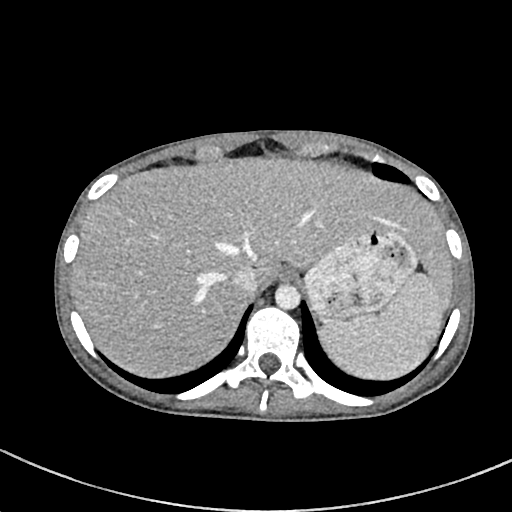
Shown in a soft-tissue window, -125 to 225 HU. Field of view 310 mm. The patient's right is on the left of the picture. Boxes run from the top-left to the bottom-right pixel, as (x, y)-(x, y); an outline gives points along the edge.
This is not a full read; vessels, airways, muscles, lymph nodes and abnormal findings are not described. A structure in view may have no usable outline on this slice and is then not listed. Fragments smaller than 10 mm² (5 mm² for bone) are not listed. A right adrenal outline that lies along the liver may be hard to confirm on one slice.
Transverse CT slice, female, 15 years old, contrast given.
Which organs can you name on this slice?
Spinal canal, right lung, left lung, esophagus, liver, spleen and stomach.
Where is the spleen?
Outline (417, 273) (430, 279) (441, 310) (439, 334) (427, 355) (407, 372) (384, 379) (360, 377) (338, 366) (322, 346) (320, 328) (333, 322) (381, 312).
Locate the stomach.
Outline (378, 229) (399, 232) (410, 241) (417, 257) (414, 271) (378, 312) (319, 322) (309, 302) (304, 282) (306, 272) (324, 251) (342, 239).
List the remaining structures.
- Spinal canal: (259, 354)-(279, 373)
- Right lung: outline (242, 323) (243, 336) (241, 338) (241, 342) (235, 354) (227, 364) (210, 377) (184, 391) (178, 391) (176, 393) (162, 393) (159, 391) (153, 391) (126, 378) (121, 373) (122, 371) (146, 380) (167, 380) (169, 378) (177, 378) (179, 376) (191, 374) (215, 360) (230, 345)
- Left lung: outline (304, 306) (307, 308) (311, 317) (321, 351) (339, 371) (352, 378) (371, 382) (389, 382) (412, 373) (411, 377) (398, 387) (377, 395) (359, 395) (345, 391) (329, 383) (313, 369) (304, 351) (304, 334) (302, 331) (302, 309); (373, 164)-(407, 181)
- Esophagus: (279, 267)-(299, 282)
- Liver: outline (242, 158) (341, 163) (365, 170) (381, 181) (416, 191) (434, 211) (445, 232) (450, 266) (447, 307) (442, 305) (422, 258) (405, 234) (388, 228) (361, 229) (328, 246) (305, 271) (295, 265) (281, 267) (246, 306) (225, 345) (202, 364) (174, 375) (145, 377) (115, 363) (97, 347) (70, 296) (68, 277) (78, 253) (87, 212) (97, 200) (134, 174) (167, 166) (214, 164)
- Bones: (64, 235)-(78, 262); outline (72, 312) (75, 312) (81, 318) (91, 340) (93, 352) (95, 354) (94, 356) (83, 346) (78, 338) (71, 322); outline (111, 174) (116, 176) (116, 180) (113, 185) (100, 196) (91, 199) (88, 196) (91, 187) (102, 177); outline (265, 308) (282, 311) (297, 325) (299, 335) (291, 365) (307, 382) (311, 384) (311, 378) (296, 363) (299, 354) (327, 384) (370, 400) (371, 403) (361, 406) (346, 405) (315, 391) (305, 397) (296, 397) (288, 384) (270, 378) (282, 364) (278, 356) (270, 351) (258, 358) (264, 378) (248, 376) (241, 379) (235, 387) (224, 380) (202, 396) (180, 399) (180, 394) (217, 374) (234, 369) (248, 357) (248, 325) (252, 317); (239, 347)-(243, 354); (260, 391)-(267, 409); (374, 155)-(384, 161); outline (419, 176) (428, 179) (434, 184) (439, 194) (439, 197) (437, 199) (431, 199) (418, 187) (416, 183) (416, 178); outline (456, 309) (459, 311) (459, 321) (457, 327) (445, 349) (436, 357) (440, 342) (446, 326) (448, 324) (450, 316); (446, 230)-(461, 258)
- Skin surface: outline (252, 130) (317, 130) (362, 138) (425, 171) (446, 194) (469, 245) (475, 309) (465, 355) (453, 374) (438, 388) (390, 413) (358, 419) (286, 422) (194, 417) (156, 411) (127, 401) (97, 383) (74, 359) (62, 337) (56, 316) (54, 264) (68, 217) (84, 189) (111, 166) (150, 148) (208, 134)